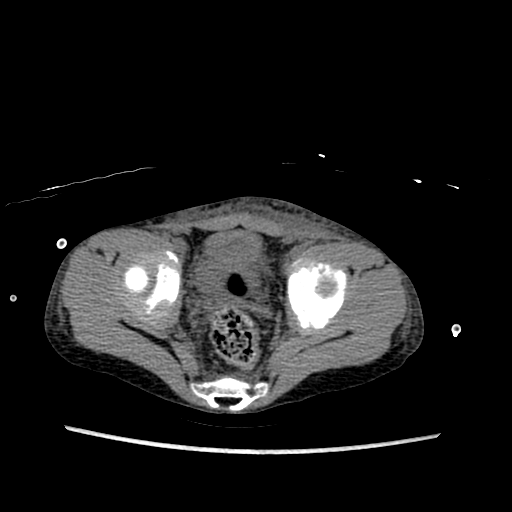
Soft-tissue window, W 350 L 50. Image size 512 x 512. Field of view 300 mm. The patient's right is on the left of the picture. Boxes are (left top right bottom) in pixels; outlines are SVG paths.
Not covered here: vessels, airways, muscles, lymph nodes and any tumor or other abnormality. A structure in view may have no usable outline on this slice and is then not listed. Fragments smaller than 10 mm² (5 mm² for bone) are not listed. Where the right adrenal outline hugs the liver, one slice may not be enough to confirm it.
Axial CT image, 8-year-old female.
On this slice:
- Large intestine: (225 271 248 297); 1.6 cm²
- Urinary bladder: (204 229 262 266); 6.1 cm²
- Rectum: (209 306 260 369); 8.5 cm²
- Right femoral head: (123 265 149 292); 2.0 cm²
- Other bones: outline M161 266L168 267L177 273L179 278L177 294L175 298L171 301L167 299H162L155 305L150 307L147 301L156 287L158 280V272Z; (168 253 175 259); outline M225 378H231L243 383L262 382L265 383L268 387L266 391L259 394L247 405L240 409L233 408L240 402L241 400L239 397L232 395L216 396L214 398L216 405L214 407L199 395L194 389L195 386L198 384H207Z; (290 266 345 327)
- Skin surface: outline M240 196H263L296 204L360 234L382 250L408 277L419 300L423 333L415 350L392 371L361 385L322 393L258 413L222 415L171 403L110 375L79 367L67 361L52 346L44 327V312L60 263L71 246L112 226Z